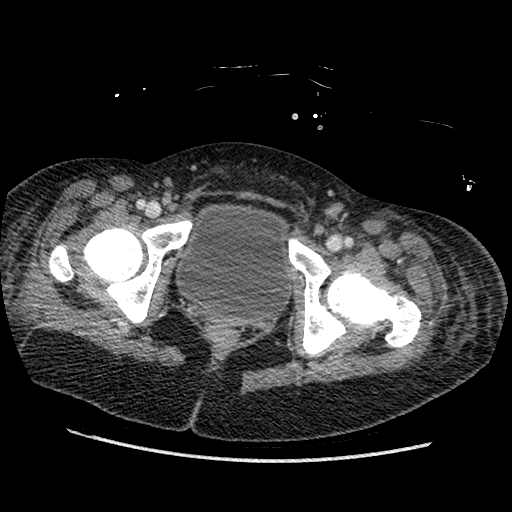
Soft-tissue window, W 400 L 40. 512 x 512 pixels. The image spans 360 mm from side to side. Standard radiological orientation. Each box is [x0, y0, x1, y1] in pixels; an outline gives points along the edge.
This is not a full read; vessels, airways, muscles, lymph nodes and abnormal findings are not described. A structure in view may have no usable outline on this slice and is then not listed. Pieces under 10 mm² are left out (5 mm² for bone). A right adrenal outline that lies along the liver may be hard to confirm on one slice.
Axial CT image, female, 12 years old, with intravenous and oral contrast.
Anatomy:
Right femoral head at outline 59,245 64,248 69,265 72,270 72,277 66,282 62,282 56,279 52,275 49,268 50,254 53,249; outline 115,228 123,228 136,238 141,248 141,260 139,266 131,275 108,282 97,276 90,269 84,258 84,249 93,237 106,230. Urinary bladder at outline 211,206 260,210 274,214 281,221 290,293 274,318 254,321 220,315 189,300 179,290 176,282 179,263 199,215. Rectum at outline 211,328 237,329 241,334 239,339 229,349 222,352 218,351 215,348 210,339 208,331. Uterus and cervix: outline 211,316 228,320 244,321 245,323 243,325 236,327 221,327 211,323 208,320 208,318. Left proximal femur at outline 347,273 358,274 380,290 396,293 416,306 419,312 418,327 409,342 395,347 384,339 393,328 393,322 389,319 370,324 357,323 342,317 331,308 329,304 331,286. The other bones are at outline 180,221 191,223 187,239 181,246 167,250 161,257 160,271 152,290 146,316 140,322 133,322 108,293 107,288 113,282 125,278 133,279 145,270 149,256 142,234 146,230; outline 291,239 296,239 318,254 329,268 330,272 318,288 318,300 345,328 343,334 316,354 308,353 302,345 306,277 290,261 289,241. The skin surface is at outline 220,142 259,144 294,154 327,170 370,198 436,214 471,233 494,260 507,291 501,326 485,364 447,393 378,427 333,439 271,445 211,441 185,431 160,431 134,425 37,383 20,354 1,296 1,217 10,192 37,171 67,160 123,158 153,162 188,148.